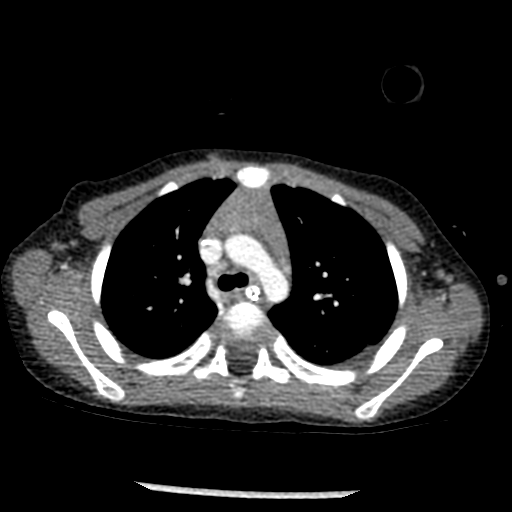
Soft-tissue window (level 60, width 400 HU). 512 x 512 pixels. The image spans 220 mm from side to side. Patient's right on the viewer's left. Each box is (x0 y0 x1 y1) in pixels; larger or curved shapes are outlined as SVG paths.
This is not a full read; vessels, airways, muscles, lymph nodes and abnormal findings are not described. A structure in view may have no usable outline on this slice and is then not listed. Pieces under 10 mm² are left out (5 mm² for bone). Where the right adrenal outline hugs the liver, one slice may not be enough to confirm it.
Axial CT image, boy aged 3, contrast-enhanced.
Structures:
Spinal canal: outline M238 342H244L249 344L253 348L256 356L255 363L253 366L244 371L234 370L230 368L226 363L225 356L227 350L233 344Z. Right lung: outline M199 180H228L233 184L196 241L197 254L204 269L203 289L215 307V316L179 351L163 357L144 355L119 338L104 314L102 287L108 261L116 241L136 217L159 198Z with a hole M188 268L193 281L186 288L177 284L175 277Z. The left lung is at outline M275 186L309 190L351 210L373 229L385 249L397 296L393 318L379 339L366 343L347 357L328 363L308 359L292 346L270 316L275 306L292 295L294 287L288 235L272 196Z with a hole M316 291H331L340 305L335 308L329 298L314 302L311 296Z. Thymus: outline M241 187L267 191L285 239L288 253L286 258L276 256L265 238L253 230L205 233L216 212L230 195Z. Esophagus at (240 283 263 302). The bones are at outline M53 310H57L66 316L82 353L96 369L123 391V396L121 398L113 399L98 391L94 379L82 363L72 347L71 343L63 332L48 320V313Z; outline M107 246H109V254L103 272L99 298L96 302L91 290L92 270L99 254Z; outline M96 322L103 326L115 340L118 345L119 352L123 359V362H118L112 359L106 353L96 336L94 329V324Z; outline M204 333L209 336V349L185 373L154 375L148 374L137 367L141 364L173 358L187 351Z; (160 182 177 193); (194 346 227 378); outline M241 302H248L254 305L260 311L262 317L261 321L253 326L249 331L245 330L241 333H238L235 329L230 326V322L225 318V316L235 305Z; (233 389 243 398); (238 167 268 187); outline M262 348L266 350L269 362L272 366L287 371L289 375L287 381H275L265 375L259 378H255L253 376V369L257 363L259 351Z; outline M278 336H281L287 346L302 360L314 366L326 369L352 372L354 374L353 380L346 384L334 386L319 383H308L297 377L277 356L274 350V343Z; (333 196 343 203); outline M432 338L440 339L442 342V346L438 350L429 353L423 357L401 383L381 402L373 415L369 417H359L356 414V410L363 404L390 387L406 371L420 347L429 339Z; outline M401 326L404 327L405 334L398 349L383 366L376 371L369 373L368 370L371 367L379 349L390 335Z; outline M389 244L392 245L397 251L403 264L406 275V293L401 303L394 271L388 255Z. Skin surface at outline M198 148L296 154L376 174L408 190L474 271L487 294L489 338L477 369L464 386L443 405L420 417L377 427L345 428L240 424L136 415L79 403L43 385L26 366L1 303L2 262L77 185L119 174L173 152Z.